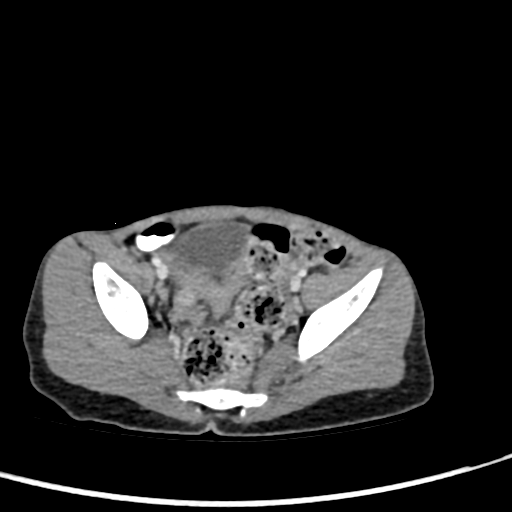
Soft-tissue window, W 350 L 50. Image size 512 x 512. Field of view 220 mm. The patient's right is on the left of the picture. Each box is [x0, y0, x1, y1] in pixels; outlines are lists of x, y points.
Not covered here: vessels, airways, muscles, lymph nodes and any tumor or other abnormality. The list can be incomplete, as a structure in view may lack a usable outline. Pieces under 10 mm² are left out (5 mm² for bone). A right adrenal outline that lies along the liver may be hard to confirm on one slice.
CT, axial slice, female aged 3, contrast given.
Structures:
| Label | Position |
|---|---|
| Large intestine | [135, 220, 178, 251]; [173, 287, 204, 321]; outline 260,222 278,223 292,230 321,231 346,247 347,258 339,267 327,268 320,264 306,265 291,252 283,263 278,280 285,303 283,318 274,328 246,337 225,323 233,314 234,303 244,287 228,285 224,276 240,261 251,228 |
| Urinary bladder | outline 218,222 237,222 248,227 247,237 239,259 226,271 204,277 191,284 181,283 177,271 177,247 180,239 193,228 |
| Rectum | outline 209,326 230,330 250,345 254,362 251,375 245,383 195,386 185,377 181,366 184,345 195,331 |
| Uterus and cervix | outline 207,282 212,282 239,290 234,295 226,311 217,319 213,317 212,310 209,304 198,294 198,287 201,284 |
| Skeleton | outline 98,262 107,264 139,294 148,320 147,328 140,338 130,338 119,332 102,311 93,282 93,267; [178, 389, 266, 409]; outline 379,268 381,269 381,276 373,295 362,312 323,349 301,360 299,358 298,342 309,317 317,309 350,290 372,270 |
| Outer skin contour | outline 206,204 257,205 287,210 335,226 394,254 408,270 422,304 433,373 432,388 426,400 410,411 376,421 258,439 131,431 76,419 47,399 30,377 23,328 38,268 50,248 77,232 112,228 |